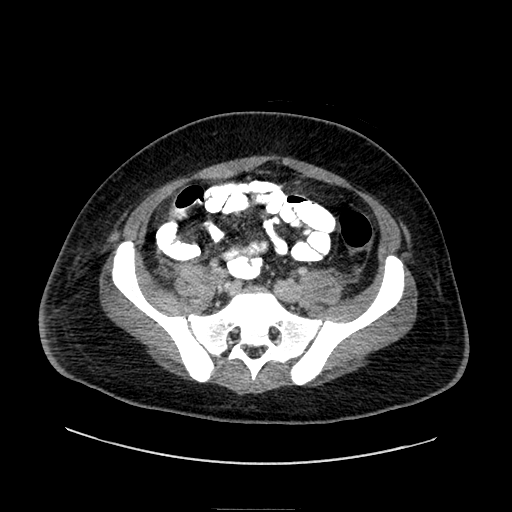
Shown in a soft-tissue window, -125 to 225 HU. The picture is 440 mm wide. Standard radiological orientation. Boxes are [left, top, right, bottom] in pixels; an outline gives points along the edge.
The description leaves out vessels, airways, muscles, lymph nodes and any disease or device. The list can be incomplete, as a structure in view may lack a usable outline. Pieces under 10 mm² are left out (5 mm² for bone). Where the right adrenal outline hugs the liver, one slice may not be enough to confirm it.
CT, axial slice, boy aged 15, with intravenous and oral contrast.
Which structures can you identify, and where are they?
Small intestine: outline 248,180 274,182 286,195 296,193 311,198 333,215 335,229 329,234 329,251 321,260 297,261 288,255 278,254 263,229 262,215 266,208 260,203 226,213 203,210 183,219 177,226 177,233 199,244 201,253 196,257 179,261 159,248 155,233 168,217 176,192 193,183 213,186; outline 207,220 211,221 225,234 216,242 211,240 204,228 203,222; [220, 240, 268, 279]
Large intestine: [337, 206, 374, 253]
Bones: outline 127,241 132,243 135,275 145,300 164,315 181,316 186,320 190,314 210,316 217,313 238,294 268,293 286,311 301,318 321,320 322,325 327,320 347,323 358,318 373,303 389,256 394,256 402,264 403,289 395,305 340,341 320,371 304,383 297,384 291,371 314,342 321,325 299,355 282,362 268,360 253,379 243,360 237,357 229,359 233,347 242,338 241,329 236,325 227,332 226,347 219,354 205,350 213,368 206,380 199,381 190,375 175,342 165,329 114,283 114,258 118,247 with a hole 188,321 191,323 193,335 187,328 with a hole 270,325 282,333 282,341 277,346 267,338 with a hole 241,343 265,344 268,348 261,357 250,359 240,348
Skin surface: outline 248,110 303,114 352,128 387,151 420,187 439,222 467,326 467,363 451,387 419,403 359,419 303,425 222,423 125,403 65,377 52,366 38,330 40,301 64,240 88,199 122,163 152,140 205,116